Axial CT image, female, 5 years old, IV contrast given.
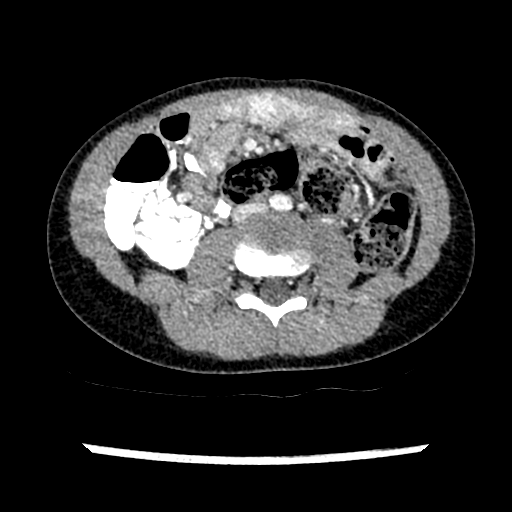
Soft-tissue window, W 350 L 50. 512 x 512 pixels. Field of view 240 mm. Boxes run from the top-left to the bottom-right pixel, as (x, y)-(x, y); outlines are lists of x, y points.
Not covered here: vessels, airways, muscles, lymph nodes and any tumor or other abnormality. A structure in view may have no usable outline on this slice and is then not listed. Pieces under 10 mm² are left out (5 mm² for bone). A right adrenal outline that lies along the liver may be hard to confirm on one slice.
Outlined structures:
| Label | Position |
|---|---|
| Small intestine | outline (261, 91) (279, 92) (357, 118) (399, 156) (412, 188) (381, 190) (349, 158) (321, 147) (290, 143) (277, 134) (263, 143) (249, 137) (241, 143) (241, 156) (225, 166) (216, 181) (217, 193) (231, 206) (230, 213) (200, 237) (181, 269) (170, 269) (156, 263) (137, 243) (126, 250) (118, 249) (106, 230) (104, 206) (112, 171) (131, 141) (149, 124) (166, 115) |
| Large intestine | outline (286, 147) (327, 160) (348, 174) (352, 200) (343, 214) (333, 218) (316, 216) (295, 195) (282, 190) (265, 193) (238, 205) (232, 205) (222, 198) (218, 185) (230, 165) (256, 154); outline (390, 189) (406, 190) (417, 202) (409, 251) (405, 259) (389, 271) (362, 273) (354, 263) (349, 236) (381, 196) |
| Skeleton | outline (242, 243) (252, 248) (254, 247) (256, 249) (262, 250) (267, 255) (288, 255) (298, 265) (301, 266) (307, 264) (307, 267) (303, 271) (294, 275) (261, 275) (258, 277) (249, 275) (240, 270) (234, 260) (235, 251); outline (244, 293) (249, 293) (259, 298) (265, 304) (272, 307) (277, 307) (289, 299) (301, 296) (305, 298) (306, 306) (302, 309) (286, 312) (278, 320) (277, 324) (274, 325) (263, 312) (254, 308) (243, 309) (238, 305) (236, 298) |
| Outer skin contour | outline (220, 77) (310, 79) (350, 88) (398, 111) (435, 143) (465, 190) (475, 237) (473, 264) (467, 284) (453, 308) (437, 325) (399, 349) (342, 367) (204, 374) (164, 367) (131, 355) (95, 333) (74, 314) (58, 291) (47, 250) (50, 204) (67, 164) (96, 131) (126, 110) (175, 88) |